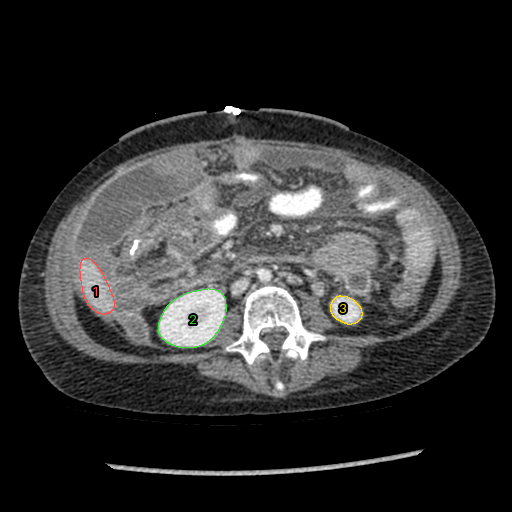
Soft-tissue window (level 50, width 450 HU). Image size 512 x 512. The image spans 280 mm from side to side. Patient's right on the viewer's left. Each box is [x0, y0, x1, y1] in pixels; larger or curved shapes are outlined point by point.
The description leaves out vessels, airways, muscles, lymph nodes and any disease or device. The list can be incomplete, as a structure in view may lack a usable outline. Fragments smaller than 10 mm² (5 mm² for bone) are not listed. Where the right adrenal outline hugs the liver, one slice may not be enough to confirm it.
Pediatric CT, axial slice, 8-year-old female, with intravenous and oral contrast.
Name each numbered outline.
1: liver
2: right kidney
3: left kidney
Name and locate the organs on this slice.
- Liver: outline 84,258 91,259 97,265 109,286 114,300 114,307 108,313 101,314 96,312 87,304 84,298 79,271 80,262
- Right kidney: outline 207,288 218,290 225,298 225,316 215,335 206,343 196,347 178,347 162,339 158,333 158,322 166,306 187,292
- Left kidney: outline 339,295 347,296 353,299 360,306 362,315 357,322 347,324 336,319 332,315 330,311 330,304 332,300
- Bones: outline 266,286 285,290 295,302 303,328 307,332 324,338 315,339 309,343 304,359 299,354 294,357 287,354 288,350 284,349 283,343 289,332 283,325 277,328 263,327 259,331 258,338 267,346 268,350 259,353 250,364 239,351 226,349 244,332 247,297
- Skin surface: outline 229,108 279,108 330,118 404,155 446,188 477,228 493,271 493,316 477,346 434,378 397,395 369,403 302,413 238,417 153,415 92,405 58,390 31,356 24,341 18,311 22,265 46,211 86,164 131,130 179,114